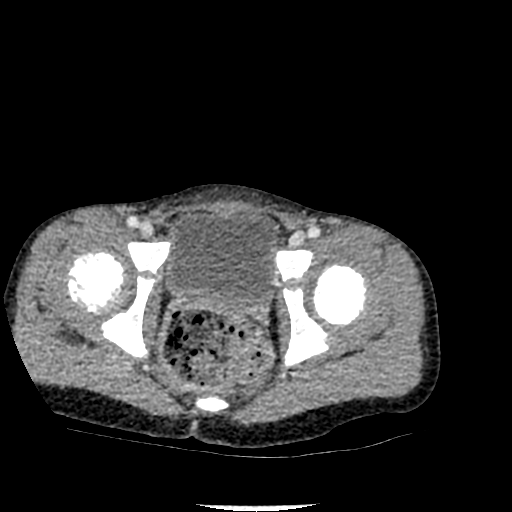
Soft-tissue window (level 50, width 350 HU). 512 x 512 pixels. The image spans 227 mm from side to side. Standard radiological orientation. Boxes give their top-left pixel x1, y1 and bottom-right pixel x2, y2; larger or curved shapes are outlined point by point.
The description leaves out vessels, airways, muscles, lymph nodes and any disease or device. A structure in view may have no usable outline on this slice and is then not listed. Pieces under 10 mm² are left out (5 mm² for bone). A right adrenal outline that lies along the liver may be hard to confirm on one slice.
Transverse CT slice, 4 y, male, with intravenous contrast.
Anatomy:
- Urinary bladder: outline [187, 213, 257, 213, 276, 222, 276, 280, 266, 298, 250, 305, 237, 305, 176, 295, 168, 289, 171, 229, 175, 220]
- Rectum: outline [191, 301, 226, 308, 258, 325, 274, 350, 271, 367, 261, 381, 242, 391, 198, 392, 184, 389, 171, 379, 160, 357, 161, 329, 174, 307]
- Right femoral head: outline [96, 252, 108, 254, 118, 261, 123, 268, 123, 281, 120, 291, 110, 302, 100, 307, 97, 311, 90, 312, 84, 305, 72, 299, 69, 292, 69, 272, 76, 258, 83, 254]
- Left femoral head: outline [334, 265, 348, 266, 365, 277, 363, 286, 366, 289, 364, 294, 366, 300, 363, 309, 357, 317, 347, 324, 329, 323, 318, 313, 314, 305, 314, 290, 318, 278, 324, 271]
- Other bones: outline [140, 277, 152, 280, 153, 284, 147, 296, 141, 323, 141, 333, 146, 350, 143, 355, 136, 356, 108, 339, 104, 335, 102, 326, 115, 315, 125, 312, 132, 305, 136, 297, 138, 279]; x1=128 y1=242 x2=169 y2=272; x1=198 y1=398 x2=225 y2=410; x1=276 y1=250 x2=311 y2=279; outline [285, 290, 301, 291, 305, 312, 325, 333, 326, 349, 324, 351, 293, 364, 288, 364, 285, 360, 291, 335, 290, 315, 284, 298]
- Skin surface: outline [206, 184, 246, 186, 312, 208, 351, 216, 382, 228, 407, 245, 429, 276, 437, 307, 440, 362, 435, 384, 428, 396, 407, 411, 364, 417, 314, 439, 258, 450, 109, 429, 77, 421, 53, 408, 24, 363, 2, 299, 12, 266, 27, 238, 49, 218, 73, 208, 144, 200]